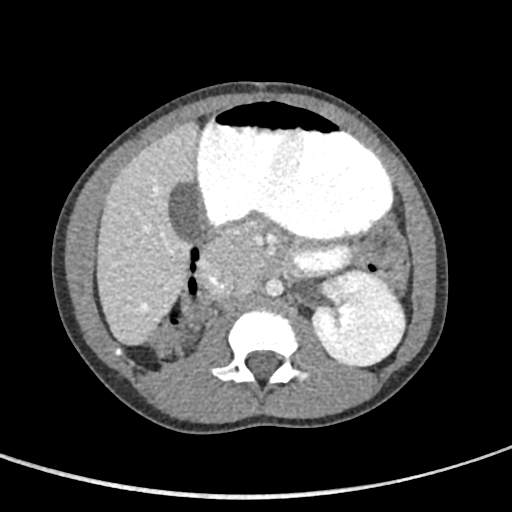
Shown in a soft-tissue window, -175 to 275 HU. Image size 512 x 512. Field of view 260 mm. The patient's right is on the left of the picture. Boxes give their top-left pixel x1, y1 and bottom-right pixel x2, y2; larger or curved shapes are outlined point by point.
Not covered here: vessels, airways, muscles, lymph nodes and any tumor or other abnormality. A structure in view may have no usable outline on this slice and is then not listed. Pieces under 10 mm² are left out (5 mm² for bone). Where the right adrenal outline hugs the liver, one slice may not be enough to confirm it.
CT, axial slice, 4 y, boy, with contrast.
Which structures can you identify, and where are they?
Spinal canal at x1=247 y1=350 x2=280 y2=378. Liver: outline [191, 121, 199, 128, 195, 147, 197, 179, 178, 178, 165, 199, 165, 214, 171, 232, 189, 245, 185, 275, 168, 309, 147, 335, 138, 343, 124, 343, 112, 332, 98, 289, 98, 248, 106, 197, 116, 177, 139, 153]; 36.8 cm². Gallbladder at x1=167 y1=179 x2=215 y2=245; 5.8 cm². Stomach: outline [253, 99, 282, 100, 309, 108, 331, 118, 360, 138, 379, 157, 391, 177, 394, 199, 387, 214, 361, 235, 327, 241, 297, 237, 259, 213, 228, 225, 213, 225, 204, 209, 197, 174, 199, 139, 212, 114]; 55.3 cm². Pancreas: x1=217 y1=219 x2=267 y2=279; 5.9 cm². Duodenum: outline [214, 240, 217, 242, 215, 254, 217, 264, 220, 270, 234, 283, 234, 290, 232, 295, 224, 301, 212, 297, 204, 288, 199, 276, 199, 265, 202, 251]; 3.2 cm². Small intestine at outline [262, 218, 291, 236, 307, 242, 327, 243, 355, 239, 353, 265, 332, 275, 300, 283, 293, 283, 278, 276, 265, 277, 264, 270, 278, 248, 279, 237, 262, 228]; 8.7 cm². Large intestine at outline [192, 246, 197, 246, 199, 250, 197, 265, 199, 281, 205, 292, 216, 303, 215, 308, 196, 345, 173, 361, 162, 361, 142, 342, 153, 331, 182, 289, 188, 272]; outline [391, 212, 397, 215, 410, 255, 409, 276, 401, 297, 383, 279, 357, 267, 355, 264, 358, 239, 377, 226]; 16.9 cm². Left kidney: outline [350, 270, 361, 270, 383, 281, 398, 299, 405, 316, 404, 330, 395, 347, 385, 357, 369, 365, 347, 364, 336, 359, 321, 341, 312, 320, 318, 307, 333, 308, 336, 303, 321, 290, 323, 281]; 17.0 cm². Bones: outline [254, 311, 270, 312, 287, 320, 297, 346, 287, 358, 271, 349, 256, 349, 248, 352, 243, 362, 253, 376, 252, 381, 239, 382, 233, 379, 221, 379, 212, 370, 228, 366, 234, 359, 234, 351, 228, 339, 230, 331, 241, 316]; x1=270 y1=361 x2=305 y2=382. Skin surface at outline [227, 82, 298, 84, 321, 90, 353, 106, 374, 122, 403, 153, 421, 181, 439, 220, 447, 256, 447, 306, 439, 338, 421, 367, 399, 390, 373, 409, 346, 421, 322, 427, 263, 426, 214, 434, 168, 429, 140, 415, 116, 397, 86, 364, 62, 323, 52, 283, 52, 244, 58, 217, 74, 184, 99, 153, 135, 122, 179, 96].